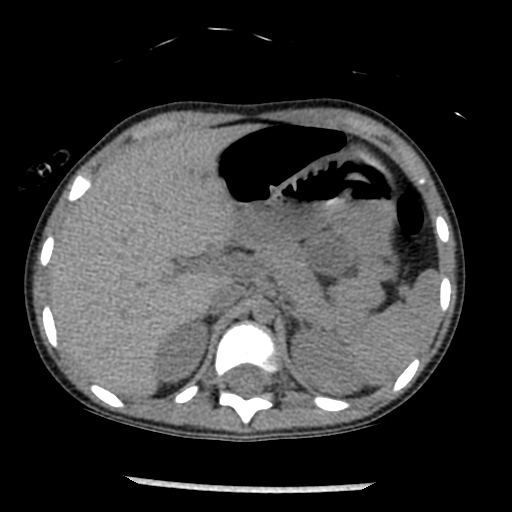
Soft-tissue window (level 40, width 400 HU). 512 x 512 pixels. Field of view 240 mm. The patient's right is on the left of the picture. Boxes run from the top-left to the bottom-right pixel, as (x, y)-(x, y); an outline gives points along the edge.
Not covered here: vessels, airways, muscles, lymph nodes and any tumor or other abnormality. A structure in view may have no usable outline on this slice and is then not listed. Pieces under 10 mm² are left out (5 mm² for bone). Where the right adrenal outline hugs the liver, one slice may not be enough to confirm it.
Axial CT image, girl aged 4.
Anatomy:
Liver: outline (252, 123) (263, 125) (230, 139) (214, 159) (216, 177) (233, 206) (234, 227) (219, 245) (180, 257) (173, 264) (178, 273) (222, 274) (233, 281) (213, 292) (204, 314) (180, 322) (163, 334) (154, 356) (157, 381) (154, 393) (143, 398) (128, 398) (90, 381) (77, 370) (64, 348) (51, 301) (50, 265) (58, 233) (66, 218) (106, 161) (119, 150) (173, 132); about 74.0 cm² on this slice
Right kidney: (156, 321)-(208, 384); about 5.3 cm² on this slice
Large intestine: outline (280, 123) (342, 130) (353, 138) (353, 143) (294, 173) (262, 203) (249, 205) (236, 200) (229, 194) (218, 173) (220, 154) (236, 139) (258, 128); (396, 190)-(423, 235); about 16.5 cm² on this slice
Spinal canal: (226, 363)-(267, 398)
Stomach: outline (358, 147) (374, 155) (393, 181) (393, 229) (385, 249) (357, 249) (328, 228) (301, 239) (277, 241) (256, 249) (242, 247) (230, 239) (240, 211) (268, 205) (276, 190) (289, 179) (320, 160); about 24.1 cm² on this slice
Pancreas: outline (280, 243) (297, 244) (301, 248) (317, 285) (330, 304) (368, 313) (349, 341) (329, 328) (308, 322) (298, 312) (274, 274) (257, 255) (258, 252); about 8.6 cm² on this slice
Left kidney: outline (304, 329) (321, 329) (330, 332) (351, 349) (362, 372) (362, 383) (355, 391) (344, 396) (332, 395) (316, 389) (303, 379) (292, 361) (290, 343) (292, 338); about 7.9 cm² on this slice
Small intestine: outline (322, 231) (331, 232) (360, 252) (379, 254) (390, 248) (398, 251) (398, 273) (382, 281) (386, 297) (377, 308) (355, 309) (330, 301) (303, 248) (304, 240); about 10.7 cm² on this slice
Spleen: outline (429, 269) (439, 275) (438, 315) (433, 332) (421, 353) (396, 379) (382, 386) (373, 386) (366, 380) (364, 368) (353, 348) (354, 335) (375, 316) (403, 303) (417, 277); about 12.4 cm² on this slice
Skeleton: (41, 237)-(53, 264); (43, 308)-(56, 345); (69, 176)-(89, 200); (92, 385)-(122, 406); (176, 386)-(196, 402); (216, 325)-(273, 374); outline (223, 393) (234, 394) (244, 400) (257, 397) (267, 400) (271, 405) (264, 409) (258, 409) (245, 422) (232, 406) (223, 405) (220, 403) (220, 398); (315, 397)-(347, 410); (394, 360)-(418, 390); (436, 217)-(448, 241); (440, 279)-(450, 309)
Outer skin contour: outline (308, 98) (353, 102) (390, 120) (427, 157) (449, 197) (463, 244) (465, 289) (457, 326) (433, 372) (406, 401) (374, 423) (344, 433) (299, 439) (220, 441) (179, 437) (113, 421) (81, 405) (44, 364) (30, 331) (24, 301) (24, 268) (30, 241) (60, 177) (117, 124) (153, 106) (186, 100) (250, 105)